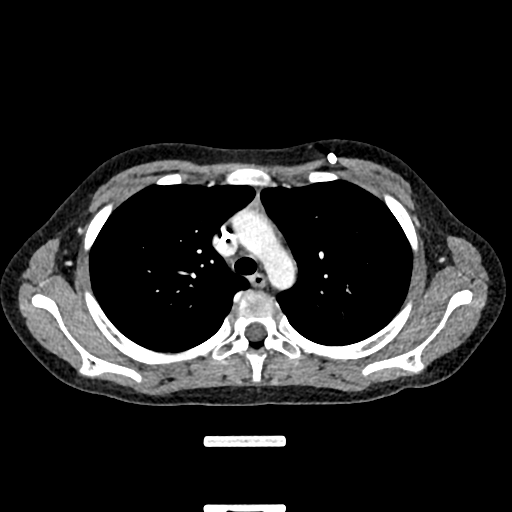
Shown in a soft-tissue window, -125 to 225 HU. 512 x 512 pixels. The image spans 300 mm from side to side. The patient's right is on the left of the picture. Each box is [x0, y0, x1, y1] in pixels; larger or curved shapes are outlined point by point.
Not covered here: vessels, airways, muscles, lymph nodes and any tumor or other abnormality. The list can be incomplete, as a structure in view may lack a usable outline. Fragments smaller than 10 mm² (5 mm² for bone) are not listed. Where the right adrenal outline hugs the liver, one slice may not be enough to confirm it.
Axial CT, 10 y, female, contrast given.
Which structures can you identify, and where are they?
[{"structure": "right lung", "location": ["outline 175,184 207,188 249,186 253,189 253,198 233,213 211,238 212,247 226,265 236,275 244,276 249,285 233,295 228,313 210,337 181,351 157,351 127,337 108,318 92,289 90,251 110,215 127,199 148,186"]},
{"structure": "spinal canal", "location": ["[245, 323, 265, 341]"]},
{"structure": "esophagus", "location": ["[247, 273, 265, 288]"]},
{"structure": "left lung", "location": ["outline 336,180 368,192 392,214 411,251 411,273 399,308 380,329 352,343 328,345 305,337 291,324 278,302 283,292 295,286 300,272 284,234 266,210 266,191 269,188 292,190"]},
{"structure": "skeleton", "location": ["outline 37,294 44,295 55,303 67,331 88,353 107,362 129,368 136,372 141,379 137,381 129,376 108,371 96,375 88,375 82,373 80,371 83,364 81,354 63,332 55,317 45,308 36,307 31,302 31,299", "outline 107,206 111,207 109,214 92,243 89,247 86,248 85,237 88,227 95,216", "outline 86,293 122,335 146,350 166,356 183,354 203,343 219,330 227,318 229,333 222,340 225,342 234,333 234,324 240,315 257,318 269,313 276,331 285,337 279,327 284,316 307,340 322,346 342,347 376,334 408,305 410,310 391,340 376,351 358,358 334,358 305,351 297,344 299,355 291,358 265,346 268,331 263,323 256,320 245,326 243,334 248,344 240,352 219,360 213,357 215,349 212,348 188,359 146,363 119,350 103,334 88,309", "[158, 174, 181, 184]", "[228, 168, 268, 183]", "[240, 300, 246, 313]", "[246, 354, 265, 380]", "[309, 173, 336, 181]", "outline 462,290 468,290 471,292 472,298 470,302 467,304 460,304 455,307 447,317 441,329 423,348 420,354 420,361 423,365 421,369 413,371 393,366 382,368 365,375 362,372 369,364 407,353 423,343 443,319 451,297", "outline 386,196 389,196 398,202 409,216 417,240 415,248 412,246 402,226 386,203"]},
{"structure": "outer skin contour", "location": ["outline 330,138 371,144 402,160 454,216 493,249 501,263 506,285 501,310 467,360 442,381 425,387 403,388 370,401 336,405 141,405 89,393 61,381 28,350 1,314 1,269 83,181 113,156 131,148 160,142 184,142 222,149 279,149"]}]